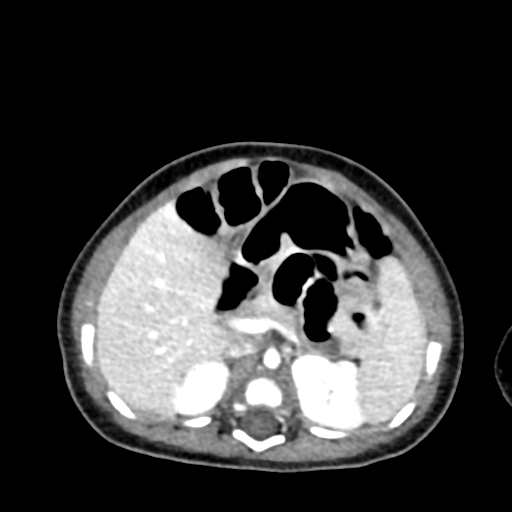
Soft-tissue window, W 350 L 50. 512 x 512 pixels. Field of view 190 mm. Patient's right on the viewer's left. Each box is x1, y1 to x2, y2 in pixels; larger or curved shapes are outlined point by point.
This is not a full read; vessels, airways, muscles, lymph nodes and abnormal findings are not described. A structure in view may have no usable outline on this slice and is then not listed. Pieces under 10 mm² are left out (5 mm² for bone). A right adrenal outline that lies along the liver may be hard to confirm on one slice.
Axial CT image, girl, younger than 2 years, with contrast.
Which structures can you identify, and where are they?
The spinal canal is at x1=240 y1=407 x2=278 y2=439. The liver is at outline [170, 200, 177, 218, 216, 245, 223, 254, 223, 268, 209, 307, 211, 317, 222, 326, 257, 336, 259, 347, 255, 353, 244, 357, 199, 357, 188, 362, 175, 377, 169, 391, 169, 402, 176, 419, 157, 421, 125, 403, 103, 375, 96, 347, 96, 318, 101, 293, 124, 248, 145, 219]. The spleen is at outline [385, 256, 392, 256, 401, 263, 412, 284, 423, 319, 425, 355, 419, 381, 408, 400, 389, 419, 372, 425, 360, 402, 358, 374, 363, 362, 379, 345, 384, 332, 379, 267]. Stomach: outline [298, 178, 322, 182, 345, 200, 351, 213, 353, 239, 367, 259, 365, 265, 345, 266, 336, 256, 322, 250, 287, 251, 264, 268, 253, 267, 236, 255, 237, 243, 245, 231]. Pancreas: outline [260, 294, 265, 294, 268, 299, 275, 305, 291, 310, 296, 319, 295, 326, 291, 328, 286, 327, 276, 319, 268, 316, 240, 316, 239, 313, 243, 305]. Duodenum at x1=212 y1=257 x2=261 y2=318. The small intestine is at outline [289, 252, 324, 252, 335, 257, 345, 268, 371, 267, 374, 270, 382, 311, 382, 332, 375, 347, 363, 359, 329, 358, 308, 350, 298, 334, 295, 312, 276, 304, 261, 291, 264, 271]. Large intestine at outline [262, 158, 275, 158, 289, 163, 293, 170, 291, 178, 229, 249, 190, 227, 175, 211, 174, 202, 182, 190, 228, 169]; outline [355, 203, 367, 208, 380, 221, 397, 251, 396, 255, 386, 254, 375, 260, 358, 244, 354, 230, 352, 214, 352, 205]. Right kidney: outline [207, 359, 217, 359, 228, 366, 230, 376, 227, 386, 218, 402, 209, 411, 197, 416, 182, 416, 175, 410, 172, 404, 174, 384, 180, 374, 190, 364, 198, 360]. The left kidney is at outline [304, 354, 332, 362, 350, 360, 356, 365, 357, 399, 363, 415, 361, 425, 348, 429, 332, 429, 320, 426, 305, 417, 291, 374, 293, 361]. The bones are at x1=81 y1=324 x2=94 y2=364; x1=108 y1=391 x2=134 y2=417; x1=185 y1=416 x2=209 y2=427; x1=233 y1=430 x2=284 y2=451; x1=246 y1=378 x2=281 y2=406; x1=310 y1=427 x2=344 y2=438; x1=390 y1=403 x2=414 y2=427; x1=426 y1=342 x2=440 y2=374. The skin surface is at outline [234, 142, 313, 146, 364, 166, 405, 201, 441, 253, 457, 288, 463, 312, 463, 365, 447, 410, 431, 432, 407, 451, 361, 467, 326, 471, 274, 473, 206, 467, 160, 459, 115, 445, 105, 439, 76, 406, 62, 369, 56, 316, 64, 281, 78, 253, 102, 221, 147, 176, 185, 154]; outline [509, 334, 510, 340, 505, 345, 501, 353, 499, 370, 501, 373, 503, 384, 510, 393, 510, 398, 507, 397, 500, 388, 494, 369, 494, 363, 498, 348, 502, 341].